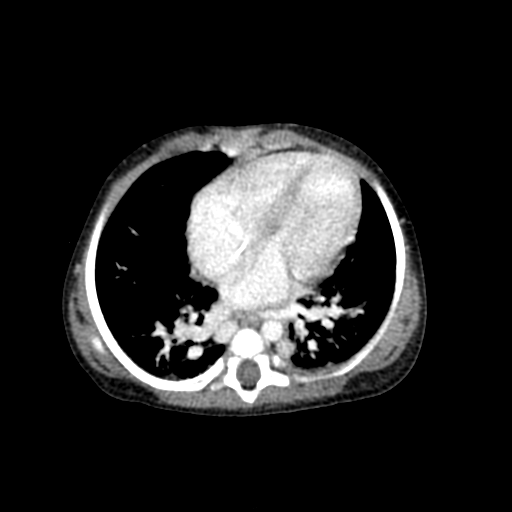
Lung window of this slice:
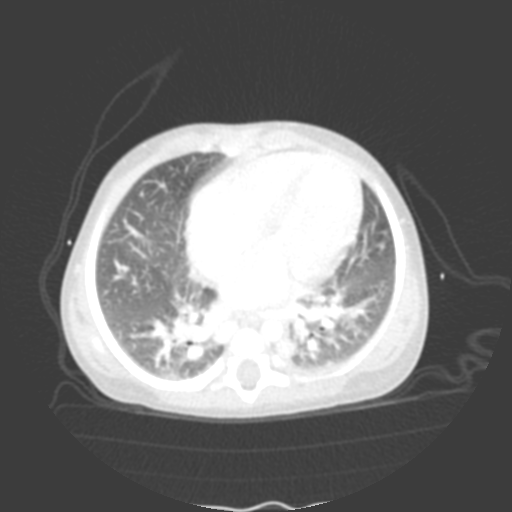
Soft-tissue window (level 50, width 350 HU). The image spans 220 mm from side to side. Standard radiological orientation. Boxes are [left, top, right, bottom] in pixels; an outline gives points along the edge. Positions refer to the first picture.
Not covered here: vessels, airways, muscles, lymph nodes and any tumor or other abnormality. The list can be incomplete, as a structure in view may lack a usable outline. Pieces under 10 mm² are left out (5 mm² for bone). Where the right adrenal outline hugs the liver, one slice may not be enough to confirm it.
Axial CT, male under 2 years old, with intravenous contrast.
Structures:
| Label | Position |
|---|---|
| Spinal canal | [238, 361, 259, 385] |
| Right lung | outline 193,151 216,151 226,158 224,167 192,194 183,233 188,276 202,287 213,289 217,295 206,308 184,304 170,327 156,321 150,334 161,340 159,353 166,357 174,348 180,348 186,360 197,360 212,346 220,345 223,351 201,371 183,377 171,372 157,374 148,371 118,342 98,299 96,257 104,228 132,184 152,166; 31.6 cm² |
| Left lung | outline 362,181 379,199 393,237 395,278 389,306 373,334 347,358 321,365 299,365 294,362 294,355 302,348 310,354 318,348 316,330 319,327 329,331 359,312 354,307 344,306 337,295 324,295 320,285 333,273 356,238 362,211; 14.6 cm² |
| Heart | outline 287,151 334,156 351,168 360,191 360,212 353,239 314,286 304,288 289,300 280,304 232,305 220,292 217,283 201,275 189,257 187,224 192,201 201,189 228,168; 38.2 cm² |
| Esophagus | [234, 311, 246, 319] |
| Bones | outline 102,215 103,218 95,249 93,279 97,303 109,332 119,348 137,367 147,374 162,380 182,381 195,378 207,371 221,358 223,367 203,387 196,390 157,388 141,380 125,367 102,337 92,315 85,283 87,255 92,236; outline 246,328 253,330 261,337 262,349 259,353 267,356 269,369 286,376 288,379 287,385 270,384 263,387 258,391 251,402 245,401 235,389 224,383 224,377 228,372 228,360 236,355 231,349 234,340 240,331 with a hole 252,356 259,365 261,377 257,383 256,389 249,392 240,388 235,376 235,369 241,358; [273, 356, 280, 365]; [296, 376, 312, 382]; outline 387,321 383,331 367,353 350,369 343,373 335,374 349,365 376,339; outline 378,188 381,189 393,210 403,239 405,256 403,280 398,299 393,308 397,282 396,245 390,220 381,197 379,195 |
| Skin surface | outline 274,122 312,126 353,143 377,164 403,204 416,236 426,288 425,330 412,367 397,384 380,394 326,407 271,415 197,415 133,403 105,392 77,361 66,336 62,314 68,266 105,180 136,148 168,132 199,125 |